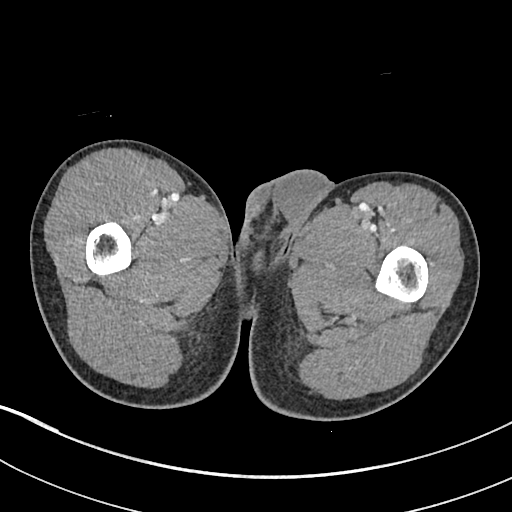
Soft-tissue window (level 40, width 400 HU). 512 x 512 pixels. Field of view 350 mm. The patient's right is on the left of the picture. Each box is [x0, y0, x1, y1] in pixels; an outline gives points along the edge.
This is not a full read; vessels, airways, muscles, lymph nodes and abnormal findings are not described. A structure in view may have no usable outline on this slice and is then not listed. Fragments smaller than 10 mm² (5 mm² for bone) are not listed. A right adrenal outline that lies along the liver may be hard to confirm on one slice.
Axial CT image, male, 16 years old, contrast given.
Anatomy:
- Gonad (testis): outline 298,170 315,170 323,174 333,184 290,222 284,220 271,199 267,201 256,217 250,220 245,218 246,201 255,188
- Skeleton: [86, 222, 131, 274]; [376, 246, 427, 301]
- Outer skin contour: outline 107,140 149,144 187,165 212,189 234,226 242,220 248,198 257,187 297,170 312,170 338,181 379,172 409,172 440,183 467,212 479,251 477,293 463,331 443,360 410,393 383,409 351,419 318,421 272,410 256,394 243,354 213,392 188,405 150,409 125,405 99,395 69,369 44,324 32,283 30,230 40,196 58,167 78,150